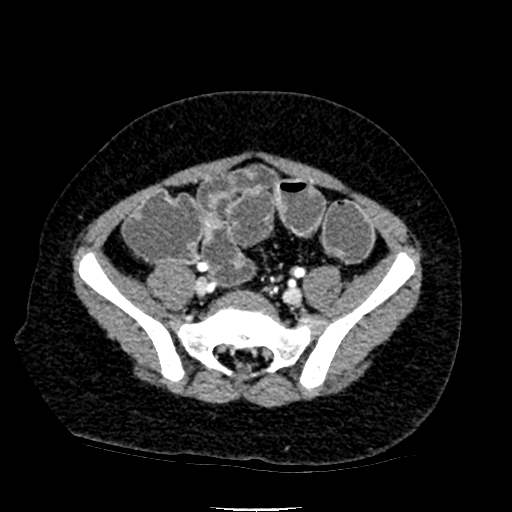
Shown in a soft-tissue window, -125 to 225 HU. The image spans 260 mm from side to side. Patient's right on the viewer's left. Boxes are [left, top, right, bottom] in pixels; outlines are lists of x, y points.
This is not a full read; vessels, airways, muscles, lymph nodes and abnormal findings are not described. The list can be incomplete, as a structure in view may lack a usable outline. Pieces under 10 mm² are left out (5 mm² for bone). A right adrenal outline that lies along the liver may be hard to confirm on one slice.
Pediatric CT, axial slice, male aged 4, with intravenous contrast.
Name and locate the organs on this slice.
- Small intestine: outline 251,164 271,168 278,172 279,177 269,188 255,186 243,190 225,211 233,242 254,265 254,273 247,280 223,287 211,280 208,266 201,259 194,263 152,263 124,241 122,231 126,218 149,193 163,189 172,197 185,193 195,199 198,186 208,177
- Large intestine: outline 283,178 298,179 316,187 328,206 338,199 356,203 368,217 375,233 368,255 356,263 344,263 323,250 321,226 311,237 295,235 280,221 275,207 272,232 251,246 239,246 230,231 229,208 245,191 254,188 270,191
- Skeleton: outline 89,253 93,254 106,277 131,304 159,322 166,329 183,370 183,375 180,379 173,381 164,376 155,346 139,323 119,306 96,291 80,276 79,264 83,257; outline 229,308 260,312 289,330 307,326 310,331 309,342 293,363 272,372 268,369 274,361 274,353 268,347 236,347 233,344 220,343 212,348 211,353 230,373 208,367 189,353 178,332 184,324 198,324 220,310; outline 401,252 412,260 413,273 393,293 363,314 348,330 331,359 323,381 312,388 304,386 300,378 320,336 330,324 351,313 369,297
- Outer skin contour: outline 231,90 310,94 362,114 388,132 410,154 436,188 454,220 462,252 462,317 449,381 425,422 404,441 374,457 335,465 291,467 155,454 91,441 73,432 54,412 20,353 18,331 26,309 42,225 70,179 115,133 142,114 190,96